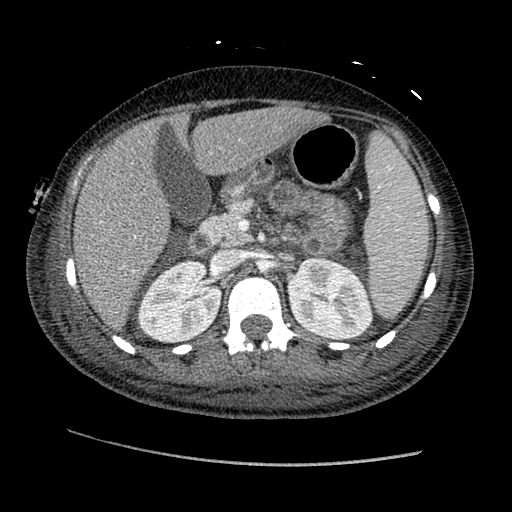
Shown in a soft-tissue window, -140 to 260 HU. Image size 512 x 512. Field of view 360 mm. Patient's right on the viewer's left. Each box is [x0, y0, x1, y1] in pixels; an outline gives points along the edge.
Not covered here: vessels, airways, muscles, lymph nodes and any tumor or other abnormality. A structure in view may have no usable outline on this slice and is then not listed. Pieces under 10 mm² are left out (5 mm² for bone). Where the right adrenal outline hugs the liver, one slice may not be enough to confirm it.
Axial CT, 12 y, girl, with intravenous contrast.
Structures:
- Spinal canal: outline 252,314 261,314 268,318 272,323 270,329 261,338 250,337 241,328 242,321
- Liver: outline 276,106 308,108 330,118 302,129 264,155 223,173 208,172 191,154 169,121 156,125 152,169 171,215 169,237 139,285 124,331 120,333 113,329 87,298 72,248 74,217 84,181 93,164 120,133 146,118 187,110 189,131 209,117
- Gallbladder: outline 166,124 170,126 208,182 209,206 204,217 198,223 188,223 174,215 156,177 155,147 159,130
- Spleen: outline 376,130 391,141 413,170 423,193 429,222 427,253 419,281 404,309 388,321 380,317 372,301 368,284 369,260 364,243 370,205 365,147 368,137
- Stomach: outline 266,157 268,157 275,164 275,168 270,178 264,181 258,181 254,177 252,171 254,165 259,160; outline 330,123 342,126 353,134 358,147 357,156 353,168 344,180 331,187 319,187 304,181 298,175 292,161 292,147 295,140 302,134 317,126
- Pancreas: outline 223,213 232,216 237,223 234,228 229,232 219,236 213,236 210,234 208,230 208,224 214,217
- Duodenum: outline 199,230 202,230 208,234 213,244 213,248 208,253 195,257 190,253 188,249 188,240 191,234; outline 229,179 235,179 241,182 243,187 243,196 238,203 225,207 220,203 218,196 220,187 226,180; outline 290,223 295,225 299,229 302,237 301,240 295,245 287,246 280,239 280,231 286,224
- Small intestine: outline 282,180 293,182 303,190 312,189 336,194 349,205 353,215 353,224 346,239 333,254 312,256 306,253 302,244 306,238 307,229 302,215 298,212 291,216 285,215 272,206 270,192
- Right kidney: outline 189,260 202,262 206,267 206,284 219,289 221,297 217,312 207,327 187,339 166,341 152,337 140,327 140,303 150,285 163,271
- Left kidney: outline 313,257 346,266 360,280 372,313 366,328 358,335 344,339 326,337 307,330 296,319 290,306 287,284 302,262
- Bones: [66, 259, 75, 285]; [113, 336, 134, 353]; [173, 344, 191, 354]; outline 256,277 267,280 275,288 282,320 285,324 289,324 287,328 294,335 286,342 284,350 271,347 272,342 267,336 272,329 271,320 263,313 250,314 240,322 239,331 245,337 243,345 246,348 249,343 252,348 250,350 238,350 231,354 225,340 230,324 228,301 238,282; [262, 342, 267, 350]; [330, 342, 348, 349]; [376, 331, 395, 347]; outline 431,273 433,273 435,276 435,285 431,293 428,296 424,297 424,287 428,276; [428, 195, 439, 213]
- Skin surface: outline 246,64 319,72 382,99 407,117 430,141 445,164 463,206 473,252 473,285 467,312 457,334 441,358 417,382 385,401 358,411 314,419 260,421 222,419 144,405 106,389 70,364 43,332 30,303 26,250 35,217 25,209 41,174 53,177 65,153 81,135 142,90 186,72